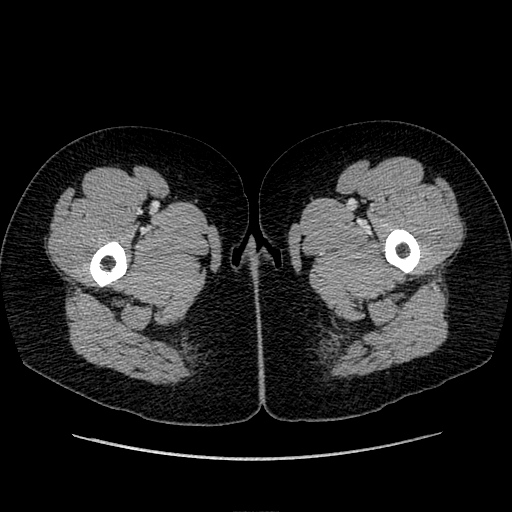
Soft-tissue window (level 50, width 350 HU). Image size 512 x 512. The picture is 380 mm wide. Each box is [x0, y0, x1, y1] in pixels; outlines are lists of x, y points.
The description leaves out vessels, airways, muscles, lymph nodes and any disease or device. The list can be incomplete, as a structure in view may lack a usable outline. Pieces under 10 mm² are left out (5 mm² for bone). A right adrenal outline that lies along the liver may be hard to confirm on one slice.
Axial CT, female aged 15, with intravenous and oral contrast.
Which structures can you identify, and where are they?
Right proximal femur: [90, 242, 125, 285]. The left proximal femur is at [385, 229, 419, 272]. Outer skin contour at outline 372,120 415,124 454,144 484,178 510,228 510,293 493,349 480,366 358,417 337,421 284,421 258,413 238,423 206,427 159,423 111,409 58,385 25,363 1,292 1,238 34,175 62,147 91,132 118,126 144,126 177,132 200,140 223,155 238,173 248,197 254,200 267,171 293,145 324,130.